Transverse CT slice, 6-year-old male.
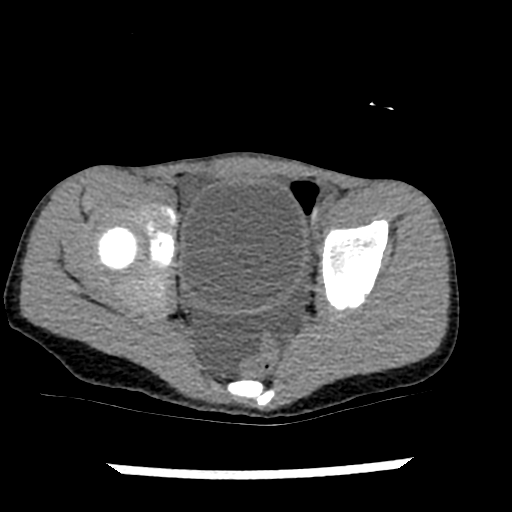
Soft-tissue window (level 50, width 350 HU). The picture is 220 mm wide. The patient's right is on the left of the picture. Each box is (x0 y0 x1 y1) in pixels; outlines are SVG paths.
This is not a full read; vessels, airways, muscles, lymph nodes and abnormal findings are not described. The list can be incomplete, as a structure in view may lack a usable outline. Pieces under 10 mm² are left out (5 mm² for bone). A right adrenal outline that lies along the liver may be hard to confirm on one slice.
On this slice:
- Right femoral head: outline M116 226L127 227L132 232L136 241L135 257L132 263L123 269H113L106 266L100 260L98 251V245L102 235L108 229Z
- Small intestine: (179 173 210 194)
- Urinary bladder: outline M222 180L275 181L290 193L303 216L307 243L301 275L281 302L261 313L231 315L205 309L188 299L180 282V240L186 214L203 189Z
- Rectum: outline M264 330L269 331L276 338L281 346L279 361L273 372L268 377L243 378L239 374L238 365L242 359L251 356L257 352L260 344L261 334Z
- Large intestine: outline M296 180H309L318 186L315 202L311 212L308 215H305L304 211L290 189L289 183Z
- Other bones: outline M158 232L169 234L173 240L172 255L170 261L165 265L152 259L151 255V240L156 238Z; (167 209 174 220); outline M242 380L256 381L260 383L262 386V394L272 391L273 395L266 403L260 405L257 402L256 396L249 397L238 395L232 393L228 389L230 384Z; outline M376 220H384L387 223V241L373 285L359 305L338 309L327 298L323 280L325 240L333 230L358 228Z
- Skin surface: outline M226 152L273 154L345 174L397 180L429 199L439 213L451 242L459 292L455 343L447 360L430 377L409 387L361 397L303 415L275 419L238 417L187 409L138 393L84 381L14 326L1 304V299L4 300L1 285L30 216L59 182L94 166L135 167Z